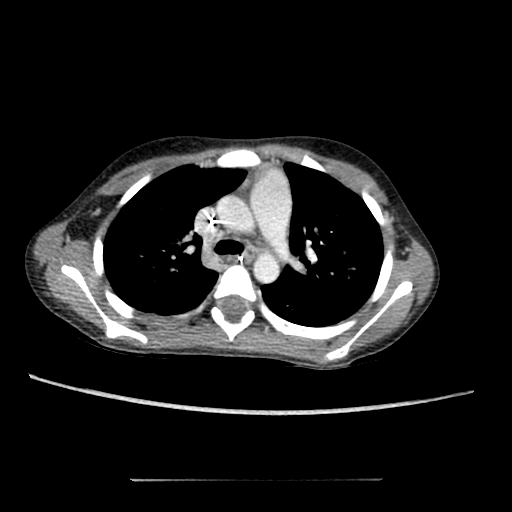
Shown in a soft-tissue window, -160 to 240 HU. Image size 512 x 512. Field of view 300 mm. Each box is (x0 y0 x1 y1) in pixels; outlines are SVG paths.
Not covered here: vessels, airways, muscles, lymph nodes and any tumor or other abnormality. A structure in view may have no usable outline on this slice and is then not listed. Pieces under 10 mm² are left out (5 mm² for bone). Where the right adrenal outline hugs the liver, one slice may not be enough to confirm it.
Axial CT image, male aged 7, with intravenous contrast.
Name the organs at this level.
Right lung, spinal canal, esophagus and left lung.
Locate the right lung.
Outline M186 165L205 170L221 168L244 172L242 181L235 188L198 209L193 227L177 241L179 245L188 243L182 251L190 256L197 247L191 242L198 236L201 264L216 272L217 278L204 298L186 311L167 315L143 311L122 299L106 275V235L122 208L137 193L163 174Z.
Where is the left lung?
Outline M289 162L322 172L356 194L371 213L381 234L383 256L371 293L353 313L329 325H302L289 321L275 313L262 296V287L274 282L287 266L304 275L308 270V264L290 248L293 201L284 168Z with a hole M306 239L312 241L318 256L314 265L309 264L302 251Z.
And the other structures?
Spinal canal: outline M231 294H236L242 297L246 304L245 313L238 318L226 317L222 312L224 300Z
Esophagus: (226 253 253 265)
Skeleton: outline M63 265L71 266L81 274L95 304L109 319L121 324L130 330L138 332L143 335L147 340L144 343L135 337L126 335L109 337L106 334V324L96 307L90 301L80 286L61 270Z; (93 239 102 274); outline M107 291L116 296L131 308V317H125L115 310L106 297Z; outline M146 176L149 177L148 180L125 202L121 203L120 202L125 193L135 183Z; outline M214 307H216L221 312L224 320L230 324H239L241 322L242 317L250 310L253 312L254 316L252 320L231 340L226 332L213 318L211 311Z; outline M235 265L243 267L247 272L251 282L252 289L255 294L254 300L252 301L246 299L236 293H231L218 298L214 296L217 287L220 283L221 277L228 268Z; outline M236 150H247L253 152L258 159L250 165L246 166H223L218 163L219 158L224 154Z; outline M262 305L279 318L299 326L310 328H325L338 326L351 321L353 323L347 329L340 333L324 339L285 334L278 330L264 315L262 311Z; (302 155 323 170); outline M403 281H409L411 283L412 288L409 293L399 297L392 302L350 344L347 352L344 355L329 359L327 357V354L344 346L351 340L380 311L392 296L395 289Z; (362 192 384 224); outline M388 252L390 253L392 258V268L390 275L382 294L377 299L373 300V295L378 283L382 264Z
Outer skin contour: outline M171 136H313L347 144L365 154L389 178L437 259V288L424 312L382 351L334 369L299 367L265 358L129 355L105 349L71 327L41 302L30 285L25 269V254L30 240L123 153L140 144Z